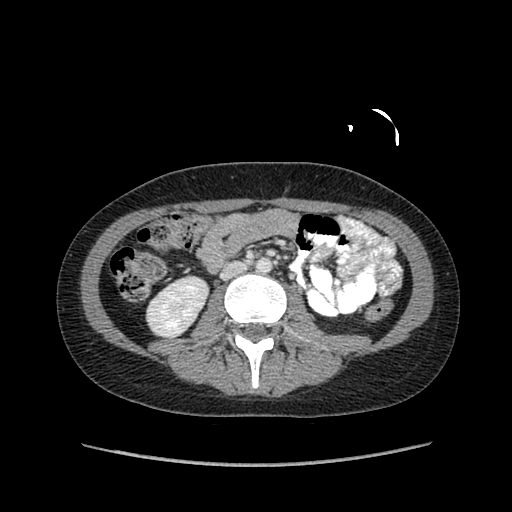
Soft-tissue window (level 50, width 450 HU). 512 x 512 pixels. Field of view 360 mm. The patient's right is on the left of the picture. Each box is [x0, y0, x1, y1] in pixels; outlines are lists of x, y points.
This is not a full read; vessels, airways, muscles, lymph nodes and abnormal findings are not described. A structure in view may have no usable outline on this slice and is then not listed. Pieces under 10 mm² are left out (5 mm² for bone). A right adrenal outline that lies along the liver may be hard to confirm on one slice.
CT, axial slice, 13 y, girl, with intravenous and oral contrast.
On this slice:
| Organ or tissue | Where |
|---|---|
| Small intestine | outline 269,208 326,216 344,214 392,239 395,256 403,269 400,288 387,297 376,293 351,313 327,316 314,310 307,297 293,284 288,270 297,248 285,235 271,234 250,242 226,259 214,274 197,259 196,253 205,233 217,220 229,214 |
| Large intestine | [108, 245, 168, 303]; [135, 210, 215, 253]; [364, 299, 394, 322] |
| Right kidney | outline 185,276 196,276 205,281 208,286 207,297 193,322 185,331 177,335 161,337 155,334 146,322 145,316 148,304 165,287 |
| Skeleton | [224, 274, 286, 323]; outline 236,335 240,335 255,344 267,337 270,337 273,340 272,347 270,349 265,350 261,356 258,370 257,387 253,387 251,384 252,382 250,362 245,352 235,344 |
| Outer skin contour | outline 224,162 314,162 346,168 396,192 432,222 442,236 455,267 459,286 459,319 451,351 441,370 425,388 396,405 350,415 198,417 161,411 118,397 97,385 80,369 64,342 56,309 60,268 76,234 104,206 149,180 184,168 |